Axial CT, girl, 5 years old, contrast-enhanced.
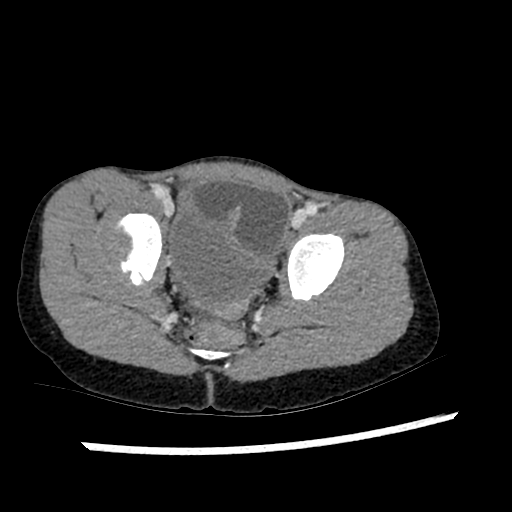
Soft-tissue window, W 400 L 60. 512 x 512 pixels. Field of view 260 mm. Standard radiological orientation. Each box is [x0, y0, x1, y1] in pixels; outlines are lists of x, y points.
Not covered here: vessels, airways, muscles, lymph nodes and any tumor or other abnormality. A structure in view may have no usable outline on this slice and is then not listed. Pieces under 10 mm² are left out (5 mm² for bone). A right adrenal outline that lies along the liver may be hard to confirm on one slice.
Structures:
Urinary bladder at outline 184,184 189,185 192,205 202,218 209,221 232,218 231,235 242,249 255,255 277,255 273,272 254,293 245,298 232,298 220,309 207,309 194,303 172,272 170,231 177,212 178,191. Rectum at outline 202,319 212,319 236,324 244,329 247,337 241,345 227,349 214,349 195,345 185,336 184,328. Small intestine at outline 205,178 252,182 287,195 291,200 291,218 280,249 268,254 249,251 234,238 232,216 216,219 202,216 193,202 192,182. The uterus and cervix are at outline 250,297 247,312 244,316 237,320 230,321 205,317 202,315 200,311 200,309 208,311 220,311 232,300 244,300. Bones: outline 130,213 147,214 151,216 157,223 161,236 161,251 152,276 148,280 143,278 141,283 137,285 133,283 130,278 131,271 123,271 121,267 121,263 127,260 133,246 132,237 119,223; [192, 349, 227, 358]; outline 311,234 332,234 341,238 344,249 343,259 335,277 323,291 317,295 312,295 308,300 295,299 289,285 288,260 295,244. Skin surface: outline 212,156 255,160 311,188 370,200 396,216 416,244 437,308 437,339 427,357 370,389 343,395 309,409 255,415 210,410 146,409 104,399 69,380 32,343 18,312 22,252 28,227 39,203 60,182 94,168 115,166 156,170.